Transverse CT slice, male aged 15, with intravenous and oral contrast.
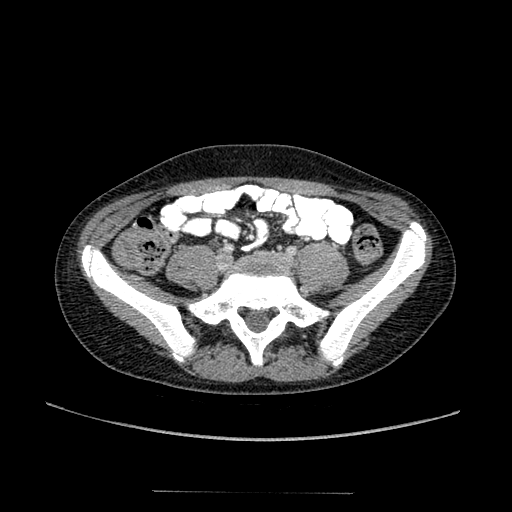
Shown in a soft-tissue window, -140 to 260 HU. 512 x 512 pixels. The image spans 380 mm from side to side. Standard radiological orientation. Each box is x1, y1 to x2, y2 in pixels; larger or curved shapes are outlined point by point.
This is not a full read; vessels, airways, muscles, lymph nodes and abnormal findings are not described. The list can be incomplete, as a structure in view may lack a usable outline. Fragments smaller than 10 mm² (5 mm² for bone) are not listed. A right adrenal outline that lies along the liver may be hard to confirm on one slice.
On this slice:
| Organ or tissue | Where |
|---|---|
| Small intestine | outline [242, 184, 334, 200, 353, 214, 348, 241, 338, 244, 328, 235, 313, 239, 285, 233, 281, 229, 286, 218, 283, 213, 259, 212, 247, 197, 223, 214, 242, 224, 243, 231, 238, 240, 222, 235, 196, 237, 185, 234, 173, 243, 161, 233, 157, 215, 164, 205, 181, 196, 226, 191]; outline [253, 218, 266, 219, 271, 226, 271, 235, 266, 243, 260, 248, 244, 252, 240, 248, 243, 245, 252, 241, 256, 237, 256, 232, 251, 222] |
| Large intestine | outline [144, 214, 148, 214, 151, 217, 158, 233, 170, 248, 163, 266, 155, 274, 127, 269, 118, 265, 112, 257, 112, 247, 117, 235, 127, 229, 135, 219]; outline [362, 224, 372, 224, 375, 227, 383, 249, 383, 254, 380, 258, 366, 265, 361, 265, 357, 261, 354, 254, 352, 243, 352, 236, 355, 229] |
| Bones | outline [88, 245, 91, 250, 97, 250, 109, 266, 134, 289, 156, 301, 176, 308, 183, 327, 194, 340, 191, 351, 182, 357, 182, 361, 174, 357, 173, 350, 145, 315, 100, 287, 90, 275, 88, 276, 81, 259, 82, 252]; outline [234, 273, 258, 277, 284, 275, 292, 281, 302, 298, 326, 311, 327, 315, 303, 327, 288, 321, 282, 331, 264, 347, 261, 364, 254, 364, 248, 349, 227, 318, 216, 324, 208, 323, 189, 308, 190, 304, 217, 291] with a hole [240, 306, 255, 309, 275, 306, 280, 312, 264, 331, 255, 333, 248, 329, 238, 315, 237, 309]; outline [412, 222, 417, 223, 426, 236, 423, 263, 362, 318, 342, 353, 341, 362, 334, 365, 324, 355, 320, 345, 321, 341, 336, 316, 369, 291, 385, 275, 393, 263, 404, 233, 411, 229] |
| Skin surface | outline [226, 144, 279, 144, 317, 152, 402, 188, 433, 213, 451, 245, 455, 281, 445, 309, 410, 349, 375, 373, 344, 385, 305, 393, 237, 396, 199, 393, 130, 377, 99, 361, 80, 343, 62, 314, 54, 279, 58, 250, 72, 221, 99, 196, 137, 174, 184, 152] |